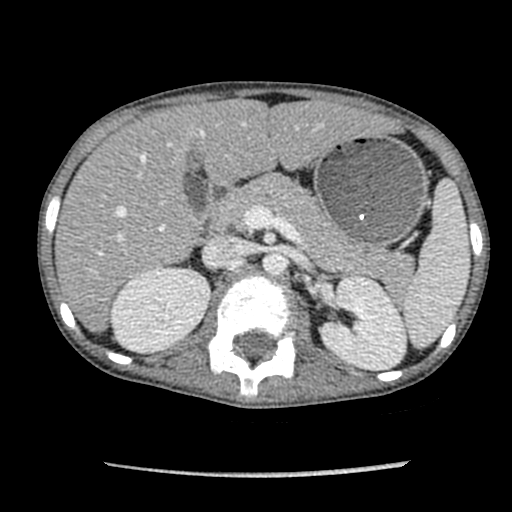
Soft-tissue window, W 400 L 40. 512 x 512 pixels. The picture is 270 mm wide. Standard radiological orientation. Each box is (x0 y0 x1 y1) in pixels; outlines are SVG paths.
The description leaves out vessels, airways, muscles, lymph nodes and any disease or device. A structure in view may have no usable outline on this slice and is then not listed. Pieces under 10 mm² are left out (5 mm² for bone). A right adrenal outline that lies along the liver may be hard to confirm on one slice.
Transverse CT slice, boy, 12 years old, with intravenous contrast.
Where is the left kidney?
Outline M348 276L375 281L389 296L399 314L406 335V352L389 369L374 371L350 365L329 351L322 341L321 327L326 322L337 321L352 327L354 316L339 307L335 300L339 282Z.
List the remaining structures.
- Vertebral canal: (239 332 269 356)
- Liver: outline M229 98L258 100L266 106L296 100L324 101L381 114L400 124L404 131L349 135L330 144L302 166L287 169L278 163L275 169L240 179L210 177L203 149L196 144L188 145L181 154L178 189L197 225L190 253L178 263L145 269L130 277L113 296L106 330L103 333L90 331L68 305L55 263L60 212L76 173L106 138L142 114L169 106Z
- Gallbladder: (181 147 208 221)
- Spleen: outline M444 177L456 183L461 198L470 250L469 279L463 299L446 328L427 347L418 349L412 345L402 309L406 291L417 269L421 246L431 228L434 191Z
- Stomach: outline M361 135L387 136L405 143L419 158L426 177L423 208L414 226L403 237L379 246L363 245L344 237L322 208L314 187V173L320 157L334 144Z
- Pancreas: outline M273 172L308 190L330 225L348 242L407 254L414 259V270L400 308L384 284L374 277L356 271L330 273L322 269L302 247L296 229L267 207L252 204L241 215L240 220L252 230L248 237L224 234L216 229V207L226 202L246 182Z
- Duodenum: (195 211 213 245); (209 182 231 205)
- Right kidney: outline M159 268H182L200 273L209 283V299L199 322L182 338L156 352L135 353L123 347L114 336L112 306L120 290L130 280Z
- Bone: (46 199 59 230); (60 303 74 327); (108 353 130 364); outline M256 276L263 277L282 290L287 319L277 335L262 327L249 328L235 334L230 350L253 370L275 355L280 340L290 337L294 349L293 370L289 377L274 374L262 378L257 384V392L246 395L241 392L237 374L225 370L218 372L212 368L209 344L217 333L218 309L228 291L234 284Z; (378 371 401 381); (441 324 455 347); (470 224 482 254)
- Body surface (skin): outline M221 81L305 82L358 90L414 112L439 129L456 147L469 170L487 223L489 265L481 299L469 328L451 355L431 374L408 387L376 397L277 409H247L110 375L86 360L61 333L48 307L40 280L37 227L42 199L63 158L90 125L124 104L174 88Z